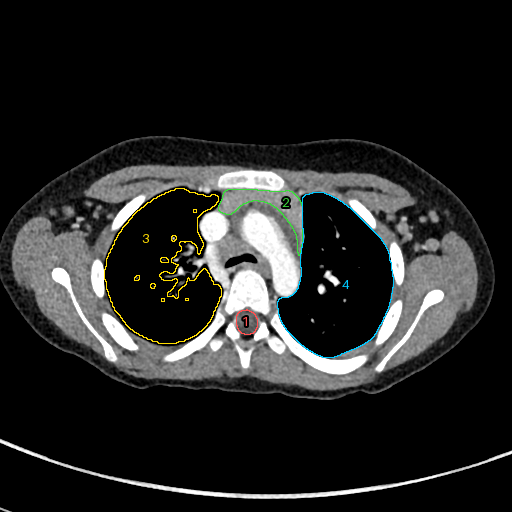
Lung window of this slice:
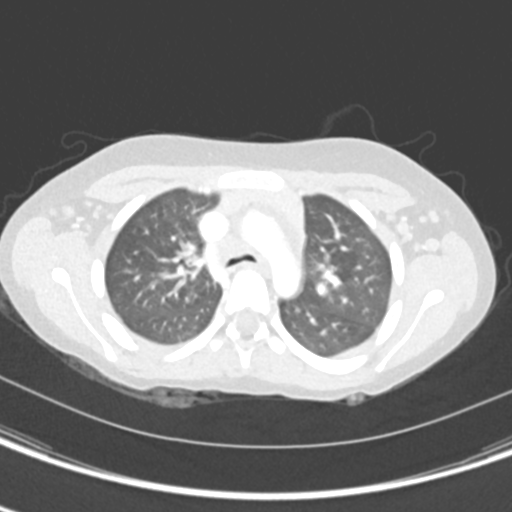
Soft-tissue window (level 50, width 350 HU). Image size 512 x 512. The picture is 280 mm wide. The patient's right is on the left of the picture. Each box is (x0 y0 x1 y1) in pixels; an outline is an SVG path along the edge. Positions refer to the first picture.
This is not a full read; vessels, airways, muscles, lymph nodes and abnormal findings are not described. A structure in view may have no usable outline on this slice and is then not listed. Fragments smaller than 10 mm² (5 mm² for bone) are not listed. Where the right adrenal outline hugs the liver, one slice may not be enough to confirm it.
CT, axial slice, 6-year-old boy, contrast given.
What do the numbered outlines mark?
1: spinal canal
2: thymus
3: right lung
4: left lung
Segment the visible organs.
Spinal canal: (236 309 257 334)
Right lung: outline M175 188L206 196L215 194L218 201L197 218V231L203 242L200 253L190 241H181V250L171 259L178 264L175 271H164L159 275L164 280L177 279L167 295L176 298L187 278L193 280L205 268L213 283L220 286L221 296L210 321L196 335L176 343H158L134 332L114 310L106 289L104 269L114 240L132 215L153 198Z
Left lung: outline M312 192H324L342 201L381 238L389 253L393 276L389 306L374 336L334 357H322L301 345L282 324L277 308L278 299L291 295L298 287L303 241L302 197Z
Thymus: outline M227 189L292 191L299 198L302 205L303 235L300 254L298 255L297 252V240L292 227L283 215L269 203L253 200L244 203L231 214L220 212L218 210V205L223 192Z
Esophagus: (253 265 269 276)
Bones: outline M58 267L62 268L69 276L71 292L81 312L94 330L111 347L115 355L114 360L106 356L104 347L101 342L79 315L67 288L54 280L52 277V271L54 268Z; (91 260 103 296); outline M104 314H108L122 326L131 340L137 346L136 349H128L120 345L113 338L104 325L102 319V316Z; outline M139 196L144 197L140 205L118 227L113 229L112 225L118 213L128 203Z; outline M218 312L223 317V322L202 347L196 349L188 355L179 359L172 361L166 359L168 355L179 350L203 333L212 324Z; (211 341 221 350); (218 171 283 189); (225 270 268 313); (226 323 239 339); (236 346 251 367); (254 323 268 340); (268 338 284 353); outline M275 314L277 315L279 322L287 333L299 345L312 354L321 358L331 360H341L357 356H364L365 360L355 369L341 374L329 373L315 368L295 354L285 343L272 324V319Z; (350 200 375 227); outline M435 289L440 290L443 293V297L441 300L428 306L422 312L409 337L390 356L382 369H376L382 360L406 334L416 319L426 295Z; outline M397 301L401 302V311L397 323L389 336L378 344L376 343V340L384 319L392 305Z; (390 243 404 284)
Skin surface: outline M157 135L257 144L345 138L373 142L398 152L443 183L476 221L489 249L494 272L493 292L485 313L471 331L443 356L399 383L375 393L337 399H308L213 389L138 388L108 377L42 338L1 289V229L29 198L60 174L114 144Z